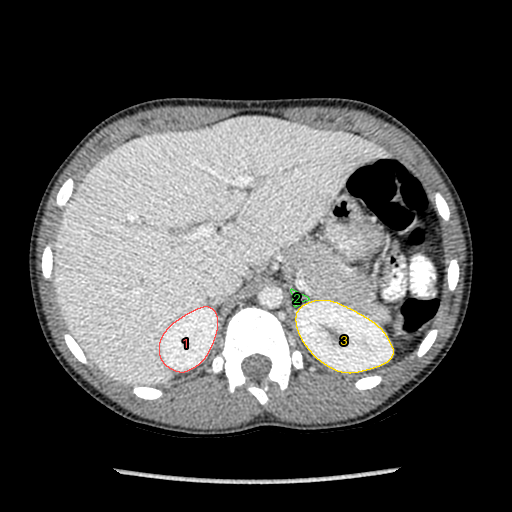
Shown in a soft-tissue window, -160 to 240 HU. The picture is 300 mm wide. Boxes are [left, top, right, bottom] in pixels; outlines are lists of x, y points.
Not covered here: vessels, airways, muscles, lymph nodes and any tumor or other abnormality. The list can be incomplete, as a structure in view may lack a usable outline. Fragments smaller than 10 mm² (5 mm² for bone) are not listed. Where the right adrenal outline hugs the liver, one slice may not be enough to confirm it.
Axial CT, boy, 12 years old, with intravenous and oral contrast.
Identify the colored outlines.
1: right kidney
2: left adrenal
3: left kidney
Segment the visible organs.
| Organ or tissue | Where |
|---|---|
| Liver | outline 250,115 280,118 323,131 349,132 369,140 389,154 358,163 313,225 238,288 192,307 166,324 157,339 155,352 159,362 173,375 171,380 155,386 135,386 120,381 89,356 60,310 56,246 64,211 89,171 127,142 148,134 202,128 |
| Right kidney | outline 203,306 212,308 217,316 217,330 213,343 205,358 198,365 184,372 175,371 166,366 160,358 160,339 173,322 |
| Vertebral canal | [241, 354, 272, 378] |
| Pancreas | outline 306,239 321,244 358,271 369,283 377,302 389,313 389,321 381,323 346,302 314,295 306,288 305,281 301,277 288,279 282,271 286,254 293,245 |
| Left adrenal | [290, 288, 309, 307] |
| Left kidney | outline 314,300 337,302 374,322 385,333 393,348 391,358 379,366 350,373 337,371 317,359 302,341 295,321 298,309 |
| Stomach | outline 341,194 351,197 378,224 385,235 383,245 369,259 352,260 344,257 328,242 322,232 324,218 |
| Large bowel | outline 388,156 401,160 423,186 435,223 433,239 415,242 401,237 378,221 345,190 347,179 357,168; [396, 296, 440, 340] |
| Small bowel | [380, 248, 436, 303] |
| Bone | [42, 248, 52, 276]; [56, 180, 72, 205]; [65, 335, 85, 361]; [134, 387, 160, 399]; outline 245,308 257,308 274,316 281,326 289,351 291,353 297,351 301,355 301,365 290,366 287,385 283,389 269,376 271,360 260,353 248,355 242,360 240,365 245,379 233,389 230,388 226,371 223,368 215,371 213,368 214,360 222,355 231,319; [250, 388, 267, 403]; [356, 376, 380, 389]; [418, 330, 436, 355]; [436, 195, 449, 218]; [448, 261, 459, 288] |
| Body surface (skin) | outline 162,98 358,100 393,116 435,157 459,196 469,226 473,258 469,300 461,327 449,350 437,366 397,403 367,421 329,431 259,427 233,435 201,437 126,419 92,397 63,368 44,336 32,296 29,252 38,206 56,170 94,127 125,108 |